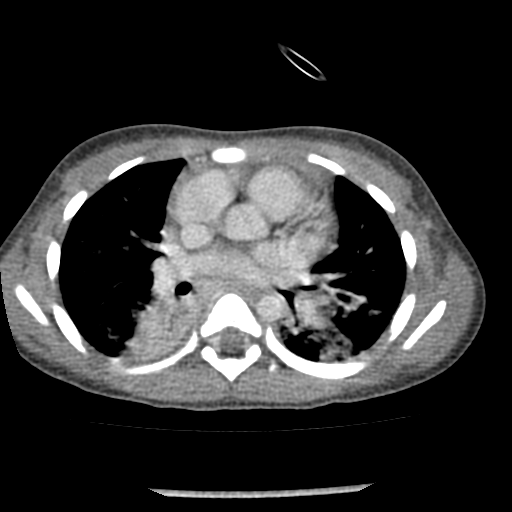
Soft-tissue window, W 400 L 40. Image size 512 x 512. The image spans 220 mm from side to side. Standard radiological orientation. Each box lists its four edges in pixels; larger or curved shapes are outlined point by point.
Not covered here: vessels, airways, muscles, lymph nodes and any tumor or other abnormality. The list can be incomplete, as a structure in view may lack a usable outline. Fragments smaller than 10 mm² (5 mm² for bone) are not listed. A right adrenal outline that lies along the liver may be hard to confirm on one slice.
Transverse CT slice, female aged 3, IV and oral contrast given.
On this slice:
Right lung: outline (178, 159) (183, 165) (167, 196) (159, 241) (142, 242) (159, 253) (147, 268) (151, 274) (147, 296) (131, 306) (130, 333) (121, 342) (121, 347) (114, 354) (105, 353) (82, 335) (64, 304) (59, 273) (66, 234) (83, 204) (111, 181) (136, 166)
Heart: outline (272, 164) (289, 166) (301, 175) (318, 192) (329, 212) (325, 244) (303, 277) (291, 284) (248, 284) (220, 277) (184, 277) (170, 273) (162, 261) (160, 247) (172, 216) (172, 197) (181, 182) (189, 174) (209, 168)
Vertebral canal: left=215, top=327, right=248, bottom=354
Left lung: left=286, top=334, right=319, bottom=359; outline (338, 177) (357, 186) (381, 207) (399, 239) (405, 262) (405, 279) (397, 306) (379, 336) (364, 348) (355, 347) (336, 321) (339, 316) (346, 318) (366, 304) (368, 298) (362, 293) (334, 285) (339, 277) (337, 273) (313, 270) (339, 246) (339, 218) (334, 200) (334, 185)
Bone: left=16, top=285, right=47, bottom=324; left=46, top=241, right=59, bottom=278; outline (54, 305) (59, 306) (66, 313) (74, 325) (80, 337) (80, 342) (84, 351) (80, 351) (76, 348) (61, 330) (55, 318) (53, 310); left=63, top=191, right=86, bottom=220; outline (138, 157) (142, 158) (140, 162) (126, 169) (115, 177) (109, 177) (110, 174) (118, 166); outline (194, 332) (197, 337) (196, 345) (191, 351) (181, 356) (172, 364) (158, 370) (149, 371) (145, 373) (130, 373) (127, 371) (129, 369) (154, 364) (175, 355) (187, 344); outline (230, 293) (240, 297) (246, 304) (261, 329) (261, 333) (258, 336) (243, 331) (232, 325) (227, 325) (207, 336) (203, 336) (201, 334) (201, 327) (208, 319) (208, 315) (212, 311) (217, 301) (222, 296); outline (253, 345) (258, 346) (260, 349) (260, 354) (253, 362) (231, 380) (216, 369) (202, 356) (201, 353) (201, 351) (208, 346) (213, 349) (216, 356) (219, 359) (242, 359) (246, 356) (246, 351); left=212, top=148, right=245, bottom=162; outline (269, 327) (274, 337) (282, 346) (292, 354) (304, 360) (327, 364) (362, 362) (364, 365) (355, 373) (342, 378) (322, 378) (301, 372) (288, 365) (268, 346) (266, 342) (266, 331); left=308, top=154, right=344, bottom=173; left=367, top=184, right=394, bottom=212; outline (411, 294) (414, 296) (415, 300) (410, 316) (402, 330) (391, 340) (391, 325) (394, 316) (402, 302) (407, 296); left=401, top=231, right=416, bottom=267; outline (440, 301) (445, 302) (445, 307) (440, 318) (431, 325) (409, 348) (404, 348) (404, 343)
Body surface (skin): outline (141, 124) (177, 124) (219, 130) (325, 126) (358, 132) (386, 144) (407, 160) (424, 180) (479, 270) (485, 301) (481, 323) (473, 340) (449, 367) (417, 385) (372, 399) (309, 409) (191, 411) (160, 408) (92, 393) (41, 371) (20, 351) (1, 305) (1, 237) (13, 227) (52, 170) (71, 150) (103, 132)